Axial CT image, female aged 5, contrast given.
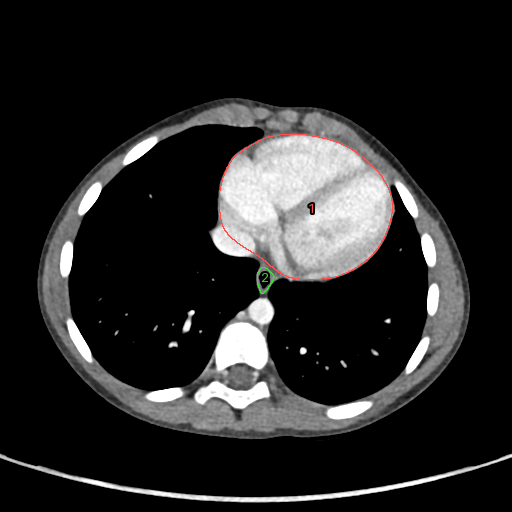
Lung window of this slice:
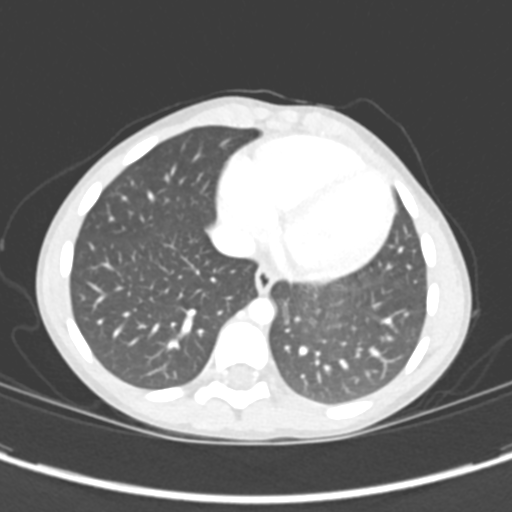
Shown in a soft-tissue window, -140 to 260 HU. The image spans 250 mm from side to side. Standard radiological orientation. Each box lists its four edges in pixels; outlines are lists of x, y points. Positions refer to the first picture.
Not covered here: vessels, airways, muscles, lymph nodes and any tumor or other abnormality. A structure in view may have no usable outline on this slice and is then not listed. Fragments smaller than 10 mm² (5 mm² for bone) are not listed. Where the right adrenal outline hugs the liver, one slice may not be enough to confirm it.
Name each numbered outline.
1: heart
2: esophagus
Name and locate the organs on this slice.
- Vertebral canal: outline (239, 364) (248, 367) (252, 374) (252, 380) (250, 384) (244, 389) (234, 388) (228, 382) (228, 373) (230, 369)
- Right lung: outline (197, 126) (256, 128) (260, 131) (256, 139) (240, 147) (225, 162) (217, 180) (214, 222) (206, 229) (211, 243) (219, 252) (256, 262) (257, 295) (221, 326) (207, 362) (190, 381) (160, 389) (137, 387) (111, 373) (96, 358) (76, 324) (70, 299) (74, 245) (84, 217) (102, 191) (127, 166) (157, 144) with a hole (192, 307) (196, 310) (192, 329) (179, 338) (185, 312) with a hole (171, 339) (177, 339) (180, 346) (169, 350) (166, 346)
- Left lung: outline (396, 196) (413, 221) (425, 263) (425, 318) (417, 343) (401, 370) (370, 393) (338, 403) (324, 403) (301, 395) (284, 380) (270, 350) (268, 333) (276, 315) (270, 289) (279, 280) (320, 286) (367, 264) (388, 237) (396, 213)
- Heart: outline (279, 134) (306, 134) (339, 142) (366, 159) (385, 181) (392, 200) (387, 231) (373, 254) (354, 269) (330, 278) (288, 277) (237, 243) (224, 230) (219, 212) (219, 190) (226, 167) (244, 148)
- Esophagus: left=257, top=267, right=274, bottom=293
- Bone: left=60, top=241, right=72, bottom=276; outline (69, 319) (74, 323) (87, 345) (90, 352) (91, 361) (88, 361) (83, 357) (72, 341) (68, 331) (67, 324) (67, 321); left=78, top=182, right=101, bottom=214; left=123, top=136, right=157, bottom=164; left=146, top=388, right=182, bottom=402; outline (215, 381) (223, 384) (227, 388) (244, 391) (251, 389) (260, 382) (264, 382) (269, 394) (266, 397) (261, 397) (254, 400) (243, 408) (234, 407) (225, 399) (217, 396) (211, 396) (203, 403) (199, 403) (195, 397) (197, 392); outline (238, 322) (246, 322) (260, 331) (264, 338) (267, 359) (260, 368) (256, 368) (244, 361) (239, 361) (218, 370) (215, 351) (221, 335) (229, 325); outline (362, 401) (370, 402) (371, 405) (361, 413) (352, 417) (334, 419) (329, 417) (327, 414) (327, 411) (330, 408); left=396, top=182, right=417, bottom=217; left=406, top=337, right=429, bottom=373; left=422, top=234, right=436, bottom=266; left=427, top=284, right=438, bottom=315
- Body surface (skin): outline (224, 98) (322, 108) (355, 122) (378, 139) (403, 165) (441, 214) (459, 250) (469, 287) (469, 315) (454, 356) (417, 396) (355, 431) (323, 439) (231, 439) (183, 433) (149, 424) (107, 401) (78, 375) (59, 350) (42, 316) (38, 300) (38, 267) (42, 249) (57, 214) (82, 179) (115, 148) (145, 129) (194, 106)